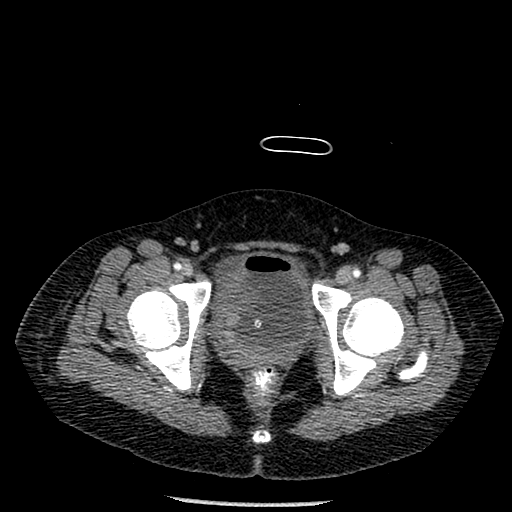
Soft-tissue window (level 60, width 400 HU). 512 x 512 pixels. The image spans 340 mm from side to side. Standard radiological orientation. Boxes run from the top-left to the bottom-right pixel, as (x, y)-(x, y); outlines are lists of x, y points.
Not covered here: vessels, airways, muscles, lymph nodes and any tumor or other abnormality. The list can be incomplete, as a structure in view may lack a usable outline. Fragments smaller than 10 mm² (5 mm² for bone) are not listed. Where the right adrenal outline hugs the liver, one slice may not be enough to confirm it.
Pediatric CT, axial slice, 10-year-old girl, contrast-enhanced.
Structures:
| Label | Position |
|---|---|
| Small bowel | (215, 257)-(236, 296); area 2.8 cm² |
| Bladder | outline (251, 252) (284, 254) (299, 271) (312, 326) (306, 340) (293, 349) (281, 352) (250, 350) (234, 342) (227, 333) (226, 319) (238, 288) (241, 258); area 30.4 cm² |
| Rectum | (245, 365)-(278, 408); area 5.0 cm² |
| Head of the right femur | (128, 291)-(180, 348); area 10.7 cm² |
| Upper left femur | outline (366, 298) (377, 298) (391, 305) (398, 314) (403, 327) (399, 342) (391, 349) (375, 356) (364, 355) (353, 350) (346, 343) (343, 336) (344, 324) (351, 309) (357, 302); outline (421, 352) (425, 353) (427, 360) (423, 370) (412, 377) (401, 378) (399, 376) (399, 373) (413, 366); area 13.6 cm² |
| Remaining bones | outline (203, 281) (209, 283) (210, 294) (206, 305) (199, 315) (200, 320) (192, 340) (189, 355) (190, 386) (183, 390) (175, 386) (146, 357) (146, 352) (150, 349) (161, 349) (170, 345) (181, 347) (186, 343) (189, 333) (188, 306) (184, 300) (176, 297) (169, 289) (176, 284); (254, 432)-(269, 441); outline (316, 283) (342, 290) (348, 293) (351, 298) (346, 306) (340, 308) (337, 312) (336, 335) (338, 347) (342, 351) (350, 348) (375, 362) (375, 367) (368, 371) (353, 389) (344, 394) (338, 394) (333, 387) (336, 366) (326, 321) (313, 302) (312, 287) |
| Body surface (skin) | outline (258, 188) (313, 196) (376, 226) (434, 240) (461, 257) (489, 290) (499, 308) (501, 324) (487, 364) (452, 419) (419, 451) (379, 467) (318, 481) (226, 478) (189, 473) (150, 463) (75, 429) (58, 417) (34, 383) (18, 349) (18, 327) (40, 287) (72, 252) (107, 232) (154, 222) (223, 194) |